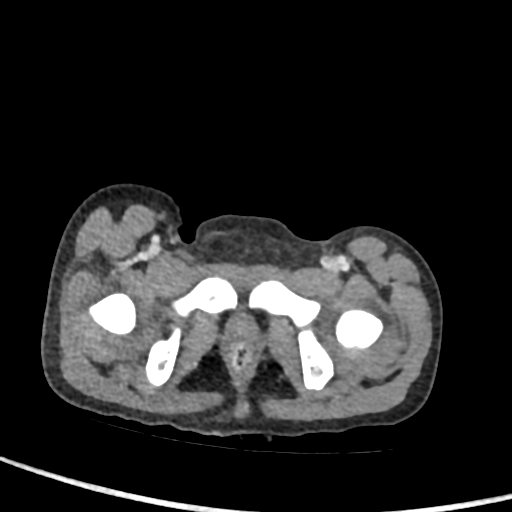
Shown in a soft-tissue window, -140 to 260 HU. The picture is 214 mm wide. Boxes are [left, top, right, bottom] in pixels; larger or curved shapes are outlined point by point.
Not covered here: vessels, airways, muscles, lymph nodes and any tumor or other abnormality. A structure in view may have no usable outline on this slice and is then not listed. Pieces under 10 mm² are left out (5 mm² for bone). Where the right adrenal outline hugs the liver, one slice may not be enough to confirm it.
Axial CT, female, 4 years old, with contrast.
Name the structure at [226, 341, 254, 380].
Rectum.
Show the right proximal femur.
At [89, 293, 135, 334]; 2.5 cm².
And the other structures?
Left femoral head: [335, 310, 383, 348]; 2.6 cm²
Other bones: outline 176,328 178,328 180,332 179,344 171,373 162,384 157,386 154,385 148,379 145,369 150,350 156,342 160,340 168,340; [174, 277, 236, 315]; outline 270,280 281,283 302,298 318,303 319,310 314,318 307,324 298,326 288,315 274,314 262,307 251,307 249,305 249,300 252,291 262,282; [298, 330, 333, 390]
Skin surface: outline 119,183 146,185 170,197 182,214 178,232 187,244 195,238 199,223 223,215 269,218 306,241 325,241 332,234 355,226 379,227 400,236 427,263 441,297 440,353 435,378 425,401 414,413 396,423 294,438 272,436 263,431 230,437 191,434 170,424 142,425 114,414 92,413 66,402 48,383 41,360 41,329 50,273 60,238 79,205 94,192